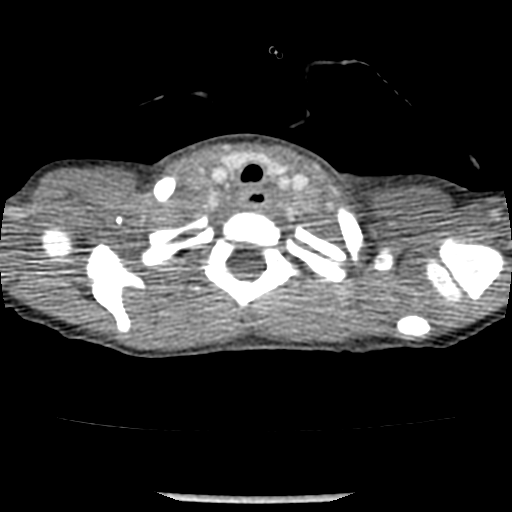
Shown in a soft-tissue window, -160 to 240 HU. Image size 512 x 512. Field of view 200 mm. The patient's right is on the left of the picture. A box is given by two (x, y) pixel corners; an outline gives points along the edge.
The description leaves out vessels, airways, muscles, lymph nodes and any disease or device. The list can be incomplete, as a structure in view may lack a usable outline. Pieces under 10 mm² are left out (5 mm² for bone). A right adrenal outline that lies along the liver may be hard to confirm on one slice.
Pediatric CT, axial slice, 3-year-old boy, IV and oral contrast given.
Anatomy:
- Spinal canal: (228, 245)-(264, 279)
- Esophagus: (232, 185)-(276, 212)
- Bones: (43, 231)-(70, 255); outline (100, 244) (107, 246) (119, 259) (122, 266) (139, 278) (144, 286) (125, 285) (121, 289) (121, 302) (130, 321) (130, 326) (126, 331) (118, 329) (114, 315) (95, 298) (92, 292) (93, 280) (87, 273) (87, 265) (93, 249); outline (204, 216) (207, 218) (207, 223) (204, 227) (192, 227) (185, 229) (167, 242) (169, 244) (184, 242) (190, 238) (195, 237) (209, 227) (213, 232) (210, 241) (193, 246) (181, 247) (176, 250) (168, 259) (166, 259) (164, 263) (146, 265) (143, 262) (142, 256) (151, 246) (149, 237) (150, 234) (161, 229) (182, 228); (153, 177)-(175, 201); outline (220, 239) (233, 246) (224, 263) (226, 270) (237, 280) (253, 282) (267, 269) (263, 253) (268, 248) (276, 249) (296, 270) (296, 273) (267, 293) (242, 306) (226, 291) (210, 280) (203, 267) (208, 264) (207, 261) (212, 248); (224, 213)-(279, 245); outline (298, 226) (312, 235) (333, 244) (344, 253) (345, 258) (339, 263) (338, 266) (344, 271) (345, 274) (340, 281) (335, 282) (323, 280) (325, 278) (322, 275) (314, 271) (305, 261) (288, 250) (286, 246) (289, 239) (302, 249) (323, 258) (329, 258) (327, 255) (295, 236) (296, 228); outline (340, 209) (345, 210) (353, 216) (362, 235) (361, 245) (356, 253) (356, 259) (352, 258) (352, 255) (346, 246) (346, 242) (343, 238) (340, 224) (338, 221) (338, 213); (375, 250)-(391, 269); (398, 316)-(429, 335); outline (432, 260) (446, 270) (451, 281) (458, 289) (460, 295) (456, 300) (448, 299) (443, 295) (428, 277) (428, 265) (432, 262); (440, 239)-(503, 299)
- Skin surface: outline (239, 133) (291, 140) (351, 172) (425, 174) (498, 195) (510, 205) (507, 210) (511, 232) (511, 279) (507, 302) (510, 306) (478, 333) (441, 347) (359, 353) (256, 350) (141, 357) (68, 337) (26, 319) (1, 301) (1, 206) (38, 170) (54, 162) (75, 158) (150, 160) (200, 140)